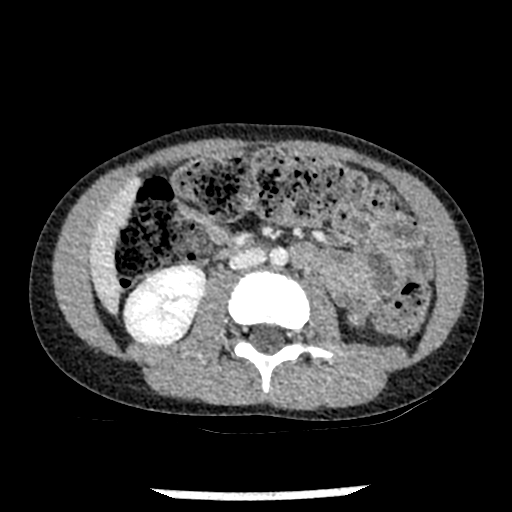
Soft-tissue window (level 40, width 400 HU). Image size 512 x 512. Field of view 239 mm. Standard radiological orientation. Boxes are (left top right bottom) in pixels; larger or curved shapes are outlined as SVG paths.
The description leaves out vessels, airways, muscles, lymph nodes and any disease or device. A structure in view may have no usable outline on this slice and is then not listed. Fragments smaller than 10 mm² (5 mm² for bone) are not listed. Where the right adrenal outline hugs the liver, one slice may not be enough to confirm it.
CT, axial slice, male aged 7, IV contrast given.
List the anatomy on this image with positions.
| Label | Position |
|---|---|
| Liver | outline M133 178L141 179L133 194L125 219L118 227L113 241V269L118 291V307L117 313L114 315L102 305L94 288L89 268V248L94 228L101 213L115 193Z |
| Large bowel | outline M260 147L306 151L359 170L369 180L387 185L400 200L403 211L392 209L374 214L341 203L331 214L316 219L281 208L266 220L255 209L254 192L251 191L244 198V214L223 223L179 199L176 203L178 211L197 221L209 237L212 251L207 263L203 266L189 262L171 263L148 274L131 289L121 291L115 269V242L141 183L154 174L167 178L178 166L197 157Z; outline M406 280H418L429 286L431 297L427 316L419 332L412 337L398 338L384 335L374 325L371 306L381 296L392 295L400 284Z |
| Right kidney | outline M173 265H195L205 277L189 327L180 338L165 346L138 341L128 332L124 323L122 311L126 298L141 282L159 270Z |
| Small bowel | outline M179 202H182L194 210L200 212L210 220L227 227L232 234L234 242L228 245L217 244L199 220L180 211L178 206Z; (213 249 225 260); outline M283 210H287L294 216L305 220H321L322 224L320 227H285L274 223L272 220Z; outline M341 205L374 217L392 211L412 213L421 224L433 253V277L430 280L405 277L392 291L377 295L362 325L353 311L331 299L313 269L295 267L288 256L289 246L298 240L355 252H361L370 244L366 237L349 235L333 227L334 213Z |
| Duodenum | (226 241 265 257) |
| Left kidney | (346 314 358 324) |
| Bone | outline M255 272L278 274L299 285L309 307V317L301 327L293 329L267 322L240 323L232 317L228 304L235 287L242 278Z; outline M242 342L251 345L255 350L267 356L273 355L283 348L295 344L300 345L304 348H320L327 351L330 356L317 357L307 350H304L294 359L280 362L272 370L269 379V387L265 390L262 386L261 374L256 366L247 358L238 355L235 351L236 346Z |
| Body surface (skin) | outline M217 123L308 125L344 132L408 160L430 175L450 195L469 224L477 244L483 273V305L479 326L467 355L443 384L398 409L343 421H300L261 415H176L111 400L81 385L54 363L34 327L29 284L36 244L56 205L84 175L110 158L176 130Z |